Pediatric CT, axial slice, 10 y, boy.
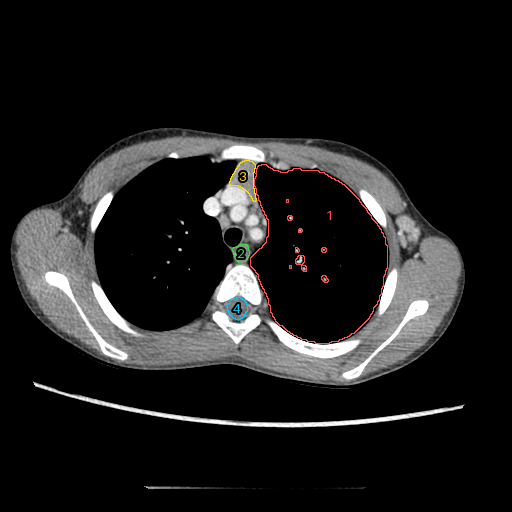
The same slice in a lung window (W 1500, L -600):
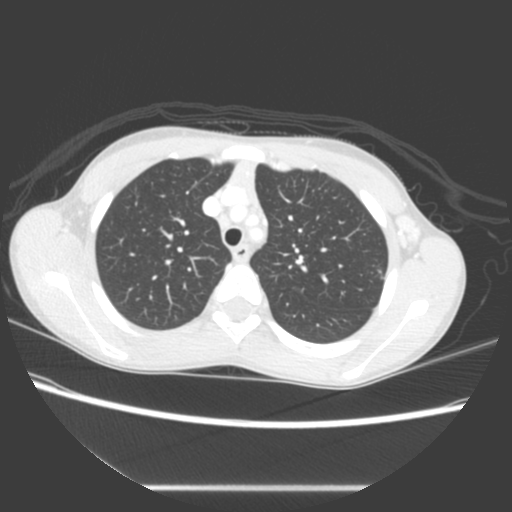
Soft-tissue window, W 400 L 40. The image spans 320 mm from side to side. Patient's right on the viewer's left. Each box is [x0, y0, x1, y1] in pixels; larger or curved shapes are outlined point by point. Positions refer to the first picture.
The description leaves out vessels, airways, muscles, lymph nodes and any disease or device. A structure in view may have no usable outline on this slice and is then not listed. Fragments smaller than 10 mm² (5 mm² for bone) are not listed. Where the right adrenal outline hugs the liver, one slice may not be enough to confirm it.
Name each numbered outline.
1: left lung
2: esophagus
3: thymus
4: vertebral canal
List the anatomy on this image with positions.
Right lung: outline 198,156 212,164 233,163 229,178 201,204 204,214 217,221 219,240 231,253 231,260 196,317 171,329 147,329 129,321 108,298 96,266 96,231 114,197 147,168 168,158 183,160
Vertebral canal: [226, 297, 247, 320]
Thymus: outline 244,160 252,161 255,164 253,173 253,187 256,198 255,201 253,201 249,194 241,187 229,184 230,178 235,169 239,163
Esophagus: [232, 244, 249, 262]
Left lung: outline 261,164 281,172 293,168 324,172 344,184 381,229 387,245 387,268 381,294 369,318 349,336 329,343 307,341 287,331 272,316 258,275 250,266 250,257 268,235 268,220 254,186 256,168
Bone: outline 50,271 60,273 67,278 75,302 82,311 89,324 106,343 125,353 127,355 124,359 107,355 102,351 98,341 86,324 73,301 64,291 57,286 49,284 46,281 45,274; outline 107,194 111,195 111,199 93,230 91,226 92,217 97,205 101,199; outline 93,283 101,289 112,307 124,321 125,324 134,333 122,329 105,314 94,294 92,287; [171, 154, 175, 157]; outline 217,311 223,312 228,317 228,320 233,323 243,323 252,314 255,314 260,321 255,327 251,329 236,343 214,320 213,314; [217, 265, 260, 304]; [223, 146, 263, 160]; outline 270,323 277,325 295,338 311,344 327,345 352,340 357,340 358,342 352,349 345,353 333,357 320,358 303,354 287,346 280,340 270,325; outline 416,300 425,300 428,303 426,311 423,314 415,316 408,320 402,326 398,333 369,360 359,375 351,378 344,377 343,374 345,372 356,368 364,362 396,330 406,314 410,304; outline 362,190 367,192 377,202 383,211 386,220 385,225 381,224 374,217 362,200 360,195 360,192; outline 393,270 395,270 397,274 394,294 388,306 382,313 380,313 380,300 384,289 384,285 389,274
Body surface (skin): outline 156,128 185,128 258,138 328,139 349,144 375,158 397,179 417,210 455,245 461,256 463,290 445,330 427,350 403,367 346,388 303,385 226,364 156,373 130,371 100,363 68,345 33,313 20,293 10,255 14,231 29,212 64,196 107,148 132,134